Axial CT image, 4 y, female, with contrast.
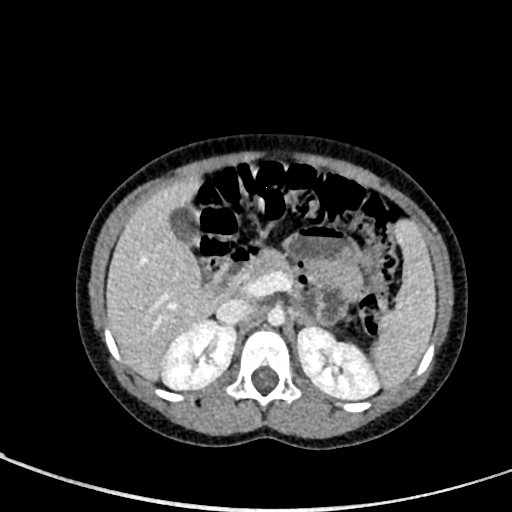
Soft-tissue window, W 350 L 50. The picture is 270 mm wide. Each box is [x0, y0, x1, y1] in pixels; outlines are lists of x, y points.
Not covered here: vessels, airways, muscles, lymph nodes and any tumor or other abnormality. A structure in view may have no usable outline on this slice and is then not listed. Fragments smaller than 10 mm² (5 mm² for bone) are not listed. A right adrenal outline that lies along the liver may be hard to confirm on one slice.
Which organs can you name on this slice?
Vertebral canal, liver, gallbladder, spleen, pancreas, duodenum, small bowel, large bowel, right kidney and left kidney.
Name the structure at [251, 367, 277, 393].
Vertebral canal.
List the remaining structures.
Liver: outline 193,177 199,180 195,193 168,212 167,224 176,240 194,259 206,296 217,304 211,315 188,326 169,341 161,356 159,376 157,380 151,380 125,361 116,344 106,309 110,266 118,241 133,214 166,186
Gallbladder: [169, 204, 198, 245]
Spleen: outline 400,219 408,219 415,225 427,249 434,283 434,316 427,345 412,371 397,384 384,388 372,363 371,352 380,339 380,322 397,306 397,296 403,282 403,252 394,229
Pancreas: outline 267,249 273,249 280,253 287,263 288,267 286,269 276,269 253,282 243,283 242,277 246,270 259,255
Duodenum: outline 254,239 261,240 263,243 262,247 256,257 243,271 234,291 224,298 211,298 208,295 208,286 228,256 236,246 245,245
Small bowel: outline 310,226 345,230 355,239 361,254 359,266 362,283 355,302 347,319 333,325 306,325 292,311 294,275 283,244 293,232
Large bowel: outline 245,161 300,162 320,166 364,184 387,204 398,264 389,294 390,311 377,323 378,335 375,338 365,332 358,314 357,298 364,284 361,259 365,241 357,233 331,224 314,224 289,212 277,221 270,221 257,210 250,210 241,219 238,242 217,270 212,272 205,266 198,252 197,192 213,172
Right kidney: outline 203,321 215,321 220,325 234,328 235,344 229,366 220,376 200,389 182,391 171,389 161,379 164,354 173,340 193,325
Left kidney: outline 306,327 325,330 338,342 351,342 356,345 377,376 379,381 377,391 363,399 345,400 332,397 318,388 304,372 299,357 298,334
Bone: [105, 330, 119, 359]; [156, 390, 182, 401]; outline 262,331 276,334 283,341 287,350 291,383 300,393 298,397 289,402 285,399 274,398 262,404 255,398 235,397 227,392 227,388 238,379 242,353 248,339 255,333 with a hole 259,365 269,365 279,376 277,386 265,397 259,394 250,380 252,371; [344, 402, 369, 412]; [418, 346, 433, 374]
Body surface (skin): outline 249,132 321,135 350,142 386,158 423,188 442,211 457,238 467,279 467,319 459,355 448,377 427,404 404,424 380,437 326,450 295,447 267,439 228,447 186,445 157,434 135,419 109,392 88,359 76,314 76,272 84,238 99,208 121,183 158,156 198,140